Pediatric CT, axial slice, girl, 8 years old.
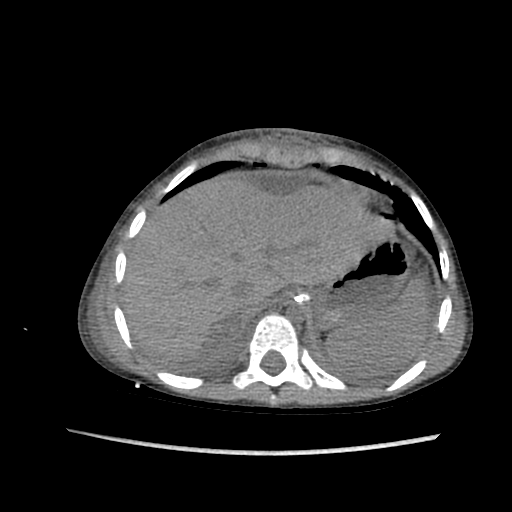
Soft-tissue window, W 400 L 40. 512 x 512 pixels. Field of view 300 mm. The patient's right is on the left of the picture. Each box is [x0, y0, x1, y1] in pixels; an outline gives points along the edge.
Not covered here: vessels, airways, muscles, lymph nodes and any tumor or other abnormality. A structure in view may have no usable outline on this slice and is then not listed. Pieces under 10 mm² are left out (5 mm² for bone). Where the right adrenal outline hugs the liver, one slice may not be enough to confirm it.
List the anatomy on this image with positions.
| Structure | Location |
|---|---|
| Vertebral canal | [260, 350, 285, 373] |
| Right lung | outline 216,163 233,163 234,165 210,177 193,183 177,192 173,192 175,188 190,175 202,168 |
| Left lung | outline 337,166 348,166 366,172 372,176 376,176 382,182 387,182 390,186 398,188 413,203 424,224 429,229 435,245 437,258 435,258 428,248 400,220 400,217 396,214 394,208 394,200 388,193 339,175 334,170 |
| Heart | [348, 190, 383, 211] |
| Esophagus | [285, 288, 313, 306] |
| Liver | outline 223,175 240,176 278,195 305,186 323,186 390,222 394,231 370,245 329,279 285,285 261,303 231,315 194,359 179,363 161,361 140,349 132,339 121,295 129,251 147,222 167,201 201,182 |
| Spleen | outline 419,275 429,288 430,316 425,343 415,360 386,381 358,381 337,372 324,355 323,337 383,311 |
| Stomach | outline 390,237 402,239 409,247 411,258 409,274 397,295 385,307 363,319 341,327 319,329 313,319 316,290 371,247 |
| Bone | outline 117,308 123,314 128,330 130,346 128,346 124,341 115,322 114,314; [116, 253, 125, 281]; [129, 212, 145, 237]; [158, 373, 201, 388]; outline 189,166 193,166 191,172 172,188 165,191 170,182 180,172; outline 268,316 278,316 285,319 293,329 297,345 297,363 305,377 311,381 308,388 302,387 293,381 283,381 278,385 270,385 258,380 241,388 234,383 237,375 248,370 252,355 250,344 258,324 with a hole 270,348 278,350 286,360 285,369 273,377 265,373 258,365 262,356; outline 304,350 322,370 339,380 343,384 343,388 323,387 318,384 310,371 302,362; outline 422,361 425,363 424,367 414,378 395,389 388,389 399,377 417,363; outline 413,196 419,199 425,206 431,218 431,227 425,221 412,198; [438, 299, 451, 331]; [440, 251, 448, 278] |
| Body surface (skin) | outline 248,128 296,128 353,140 388,158 427,199 449,235 473,312 469,346 459,364 446,377 404,397 365,407 260,409 202,403 159,393 142,383 115,375 87,351 78,330 80,297 108,235 126,207 191,148 215,136 |